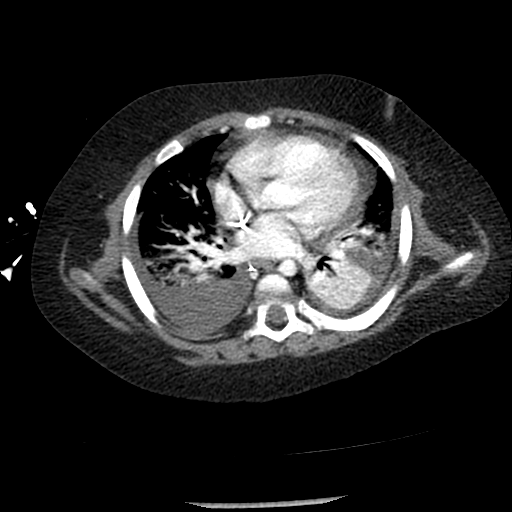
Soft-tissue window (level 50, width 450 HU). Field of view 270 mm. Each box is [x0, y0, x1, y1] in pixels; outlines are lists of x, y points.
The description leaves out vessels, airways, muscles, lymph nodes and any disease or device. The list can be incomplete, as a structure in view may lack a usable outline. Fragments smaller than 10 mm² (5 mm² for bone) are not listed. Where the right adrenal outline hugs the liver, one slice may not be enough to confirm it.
CT, axial slice, 2 y, boy, IV contrast given.
Structures:
Vertebral canal: [266, 305, 287, 326]
Right lung: outline 212,131 228,134 232,144 224,169 212,185 216,212 214,232 178,247 173,255 175,263 170,268 153,270 141,258 135,242 136,208 142,187 157,166 180,152 196,136; area 23.2 cm²
Left lung: [366, 171, 392, 227]; area 3.0 cm²
Heart: outline 271,128 302,129 332,136 358,157 366,173 355,211 346,223 321,246 289,259 259,258 230,245 216,221 209,191 210,172 219,155 247,136; area 44.9 cm²
Esophagus: [245, 262, 266, 272]
Bone: outline 124,258 126,258 130,262 153,308 153,317 155,322 150,320 140,309 128,287 122,265 122,261; outline 137,185 139,186 139,196 135,207 135,212 132,222 127,232 125,232 123,227 123,214 125,202 131,191; [156, 140, 182, 163]; outline 268,302 271,303 265,311 266,313 264,323 271,330 281,331 287,325 288,319 283,304 290,304 294,308 295,316 302,322 310,325 313,329 312,332 309,333 307,331 296,330 279,341 263,334 255,334 247,338 244,338 244,334 256,326 258,320 258,307 261,305 265,305; [245, 116, 269, 128]; [259, 275, 287, 290]; outline 392,288 395,288 393,297 383,312 368,326 358,330 337,330 327,328 322,325 318,327 299,309 299,302 302,300 311,308 326,316 335,319 352,320 371,308; outline 356,136 367,140 383,153 392,167 394,173 393,178 389,176 377,161 355,139; [399, 206, 411, 262]; [447, 253, 471, 267]
Body surface (skin): outline 309,74 347,76 392,94 479,171 510,218 510,295 490,312 430,335 355,375 294,396 265,402 217,403 148,391 113,374 64,338 36,303 29,263 41,210 91,136 127,104 161,88